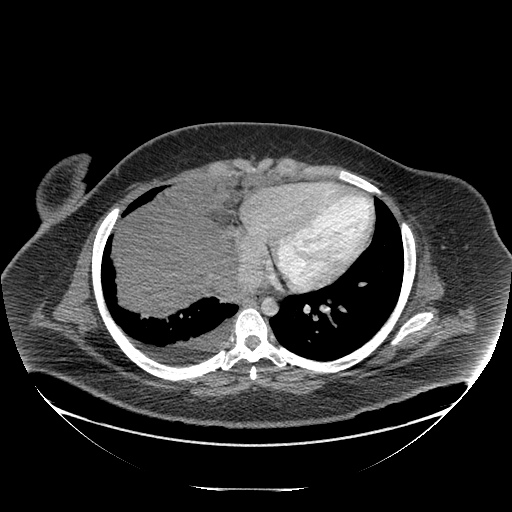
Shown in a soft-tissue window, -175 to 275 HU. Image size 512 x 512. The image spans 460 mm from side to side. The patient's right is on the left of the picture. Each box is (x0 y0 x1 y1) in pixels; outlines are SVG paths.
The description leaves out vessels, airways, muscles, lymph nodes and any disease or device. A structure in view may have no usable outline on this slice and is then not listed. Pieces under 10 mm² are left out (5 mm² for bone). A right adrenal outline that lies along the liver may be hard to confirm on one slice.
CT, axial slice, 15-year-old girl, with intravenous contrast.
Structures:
[{"structure": "spinal canal", "location": ["(245 335 259 347)"]},
{"structure": "right lung", "location": ["outline M107 247H109L110 262L114 269L116 303L121 308L137 314L141 320L156 318L167 323L174 315L181 319L184 310L204 298H215L220 304H233L237 309L233 315L225 317L215 327L195 336L190 335L187 339H177L163 345L141 341L129 335L115 321L107 305L101 277L103 255Z", "outline M153 189H156L158 191L149 201L143 203L130 211H127L131 203L143 194Z"]},
{"structure": "left lung", "location": ["outline M377 199L394 217L402 241V280L394 306L376 332L345 355L333 359H311L287 349L277 339L271 319L289 296L313 294L332 285L351 268L373 240Z with a hole M359 281L368 283L359 288L356 285Z with a hole M327 297L333 301L331 315L339 326L337 328L318 310V305Z with a hole M305 303L310 304L312 313L319 315L317 322L302 311Z with a hole M339 303L349 311L347 314L335 309Z"]},
{"structure": "heart", "location": ["outline M310 180H331L369 196L374 205V227L368 243L334 281L317 289L267 293L243 288L238 281L231 231L239 202L259 188Z"]},
{"structure": "right breast", "location": ["outline M76 153L85 154L91 158L82 178V182L86 185L83 200L79 206L56 222L52 224L44 223L41 221L37 210V185L44 174L55 163Z"]},
{"structure": "left breast", "location": ["outline M389 171L445 174L464 181L481 194L509 254L508 268L501 285L469 290L449 276L423 223L374 179L375 173Z"]},
{"structure": "bones", "location": ["outline M114 209L118 210V214L105 240L100 260L99 282L104 308L134 348L168 367L187 368L221 351L229 352L236 344L238 316L249 308L260 315L266 325L268 342L279 350L282 347L301 358L328 363L360 349L390 320L399 302L405 271L403 224L409 228L414 239V276L406 301L384 339L369 354L344 369L315 371L287 361L281 367L267 357L252 362L241 358L228 369L219 366L193 378L166 379L142 368L123 351L98 307L92 277V252L100 225Z with a hole M252 334L260 339V343L251 351L244 342Z", "(250 366 256 379)", "outline M341 172H347L349 174H352L365 180L374 186L379 191V193L376 191H368L349 181L342 179L340 177Z", "outline M429 312L432 314V317L424 326L420 329L408 333L397 343H392L401 328L410 319L417 314Z"]},
{"structure": "skin surface", "location": ["outline M211 122H271L327 130L360 142L406 166L449 174L475 188L486 201L499 236L511 251V287L502 325L492 355L477 379L468 387H443L342 421L274 429H229L223 426L200 427L133 413L59 379L30 371L24 364L11 330L0 276L39 225L34 190L40 178L62 157L87 151L94 157L85 181L94 184L130 152L152 138L185 126Z", "(434 411 442 417)"]}]